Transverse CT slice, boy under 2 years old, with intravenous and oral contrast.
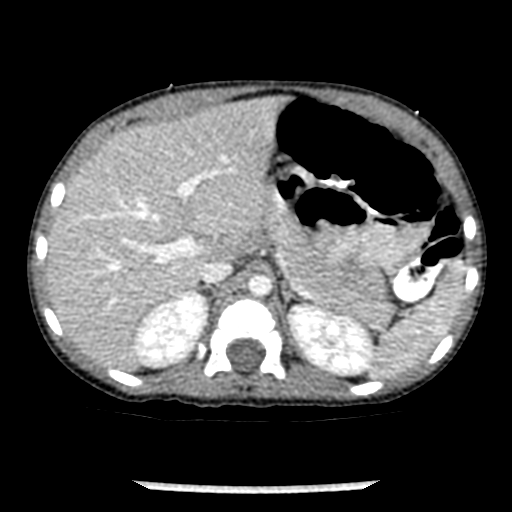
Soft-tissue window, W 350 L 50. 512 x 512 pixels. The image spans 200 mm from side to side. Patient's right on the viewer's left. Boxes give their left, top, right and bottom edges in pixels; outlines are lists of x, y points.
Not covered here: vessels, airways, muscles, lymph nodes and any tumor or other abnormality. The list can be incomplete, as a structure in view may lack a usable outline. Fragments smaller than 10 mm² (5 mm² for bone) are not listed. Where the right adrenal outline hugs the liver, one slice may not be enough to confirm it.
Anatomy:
| Organ or tissue | Where |
|---|---|
| Spinal canal | left=229, top=344, right=261, bottom=371 |
| Liver | outline (274, 95) (290, 95) (291, 98) (273, 119) (273, 139) (266, 170) (267, 202) (259, 227) (244, 234) (228, 256) (202, 261) (195, 285) (164, 297) (143, 314) (130, 340) (130, 353) (138, 364) (134, 371) (107, 367) (90, 358) (61, 326) (47, 286) (50, 233) (62, 200) (77, 174) (102, 146) (122, 134) (172, 122) (209, 108) |
| Spleen | outline (457, 258) (464, 266) (464, 285) (457, 313) (444, 336) (420, 362) (407, 371) (387, 379) (371, 378) (368, 373) (382, 335) (432, 294) (446, 267) |
| Stomach | left=270, top=168, right=309, bottom=211 |
| Pancreas | outline (270, 214) (288, 217) (311, 255) (323, 267) (367, 278) (382, 287) (385, 298) (397, 308) (383, 330) (370, 327) (353, 314) (324, 307) (300, 286) (286, 268) (275, 241) (264, 228) |
| Small intestine | outline (311, 185) (345, 192) (377, 218) (421, 214) (444, 195) (459, 216) (461, 230) (434, 239) (392, 272) (384, 283) (336, 269) (325, 265) (314, 255) (290, 215) (297, 197) |
| Large intestine | outline (301, 98) (314, 98) (347, 108) (383, 125) (421, 150) (437, 172) (440, 190) (434, 203) (417, 213) (378, 215) (349, 192) (317, 179) (291, 162) (278, 145) (276, 123) (284, 106); outline (445, 236) (457, 237) (461, 242) (461, 249) (443, 265) (427, 292) (414, 300) (405, 300) (396, 296) (391, 282) (394, 274) (431, 244) |
| Right adrenal gland | left=201, top=286, right=216, bottom=299 |
| Left adrenal gland | left=281, top=282, right=299, bottom=307 |
| Right kidney | outline (185, 292) (202, 295) (208, 305) (207, 319) (197, 341) (182, 359) (171, 365) (151, 367) (141, 363) (135, 358) (133, 352) (134, 335) (141, 321) (157, 305) |
| Left kidney | outline (298, 302) (346, 314) (360, 321) (371, 338) (372, 356) (369, 366) (359, 373) (341, 375) (310, 363) (298, 347) (288, 325) (288, 311) |
| Skeleton | left=36, top=236, right=47, bottom=259; left=44, top=308, right=61, bottom=334; left=51, top=183, right=64, bottom=206; left=109, top=370, right=141, bottom=386; outline (245, 299) (265, 307) (274, 321) (272, 328) (277, 332) (281, 341) (279, 364) (284, 373) (282, 378) (277, 377) (272, 372) (263, 372) (260, 369) (266, 356) (266, 349) (258, 339) (251, 336) (234, 338) (226, 345) (225, 354) (230, 369) (218, 370) (209, 376) (204, 372) (212, 353) (210, 341) (218, 328) (223, 311) (237, 301); left=351, top=381, right=381, bottom=394; left=430, top=336, right=451, bottom=362; left=464, top=217, right=475, bottom=238; left=466, top=268, right=477, bottom=290 |
| Outer skin contour | outline (229, 79) (335, 83) (383, 94) (426, 119) (459, 159) (483, 223) (485, 286) (477, 315) (460, 348) (437, 375) (415, 391) (380, 405) (340, 409) (205, 409) (166, 402) (133, 403) (106, 395) (84, 382) (63, 365) (46, 343) (30, 302) (27, 247) (38, 200) (59, 160) (89, 124) (127, 100) (167, 86) |